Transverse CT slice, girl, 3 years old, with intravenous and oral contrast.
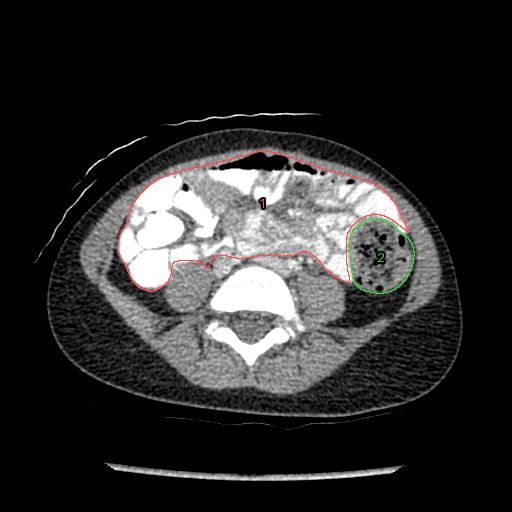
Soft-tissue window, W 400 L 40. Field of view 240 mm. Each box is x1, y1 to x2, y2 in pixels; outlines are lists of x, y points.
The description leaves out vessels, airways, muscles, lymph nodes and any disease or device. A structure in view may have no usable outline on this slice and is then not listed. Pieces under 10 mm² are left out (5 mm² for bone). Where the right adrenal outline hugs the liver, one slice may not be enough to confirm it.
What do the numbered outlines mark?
1: small intestine
2: large intestine
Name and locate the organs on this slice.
Small intestine: outline [262, 150, 376, 184, 395, 202, 408, 230, 379, 214, 358, 220, 346, 237, 348, 282, 329, 273, 314, 256, 303, 251, 294, 255, 245, 258, 217, 255, 208, 267, 195, 260, 179, 260, 172, 264, 168, 281, 158, 289, 149, 291, 138, 287, 118, 252, 119, 235, 138, 195, 150, 183, 168, 174]; about 52.8 cm² on this slice
Large intestine: outline [370, 218, 381, 218, 390, 222, 408, 237, 413, 246, 414, 255, 409, 274, 398, 287, 388, 292, 365, 291, 356, 286, 352, 278, 350, 235, 355, 227]; about 8.7 cm² on this slice
Skeleton: outline [213, 322, 216, 324, 217, 328, 228, 328, 235, 334, 239, 340, 247, 344, 254, 344, 258, 342, 275, 328, 280, 328, 288, 334, 290, 333, 290, 330, 288, 328, 290, 328, 293, 332, 293, 335, 290, 335, 285, 341, 274, 342, 265, 351, 259, 354, 253, 363, 249, 364, 227, 342, 223, 340, 217, 340, 206, 331, 208, 326]; outline [251, 266, 263, 267, 281, 278, 289, 290, 296, 318, 265, 310, 223, 311, 210, 304, 217, 291, 230, 276, 238, 270]
Outer skin contour: outline [234, 126, 301, 132, 349, 146, 395, 176, 426, 208, 451, 256, 462, 320, 455, 359, 445, 376, 429, 392, 401, 405, 344, 417, 247, 415, 171, 405, 133, 395, 91, 377, 61, 350, 48, 318, 48, 283, 58, 249, 77, 219, 120, 178, 155, 153, 195, 134]